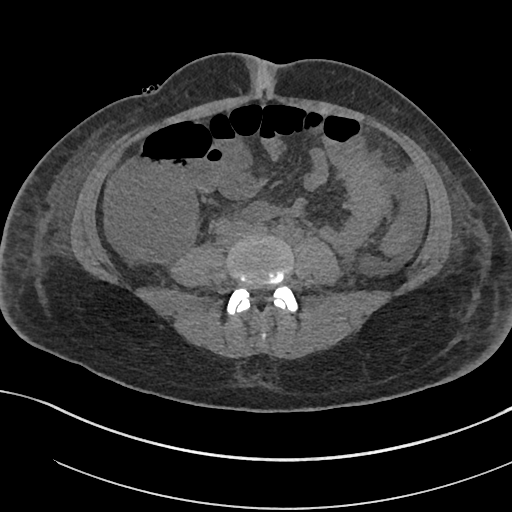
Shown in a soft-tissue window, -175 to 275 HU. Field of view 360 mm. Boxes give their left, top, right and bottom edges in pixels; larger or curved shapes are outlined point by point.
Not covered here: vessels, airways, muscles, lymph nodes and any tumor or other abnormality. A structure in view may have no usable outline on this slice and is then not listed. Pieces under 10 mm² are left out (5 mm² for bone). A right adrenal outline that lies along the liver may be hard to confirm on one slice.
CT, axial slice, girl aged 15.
Structures:
[{"structure": "small intestine", "location": ["outline (254, 102) (298, 106) (362, 122) (361, 149) (382, 174) (388, 203) (379, 223) (363, 241) (354, 259) (343, 259) (297, 217) (279, 215) (256, 222) (240, 215) (256, 200) (290, 208) (296, 198) (304, 198) (309, 201) (305, 218) (311, 224) (341, 230) (351, 214) (344, 206) (347, 191) (336, 169) (332, 165) (328, 167) (326, 182) (315, 191) (307, 191) (303, 186) (303, 177) (314, 166) (308, 151) (313, 147) (324, 148) (320, 135) (295, 132) (284, 137) (283, 142) (289, 152) (278, 162) (270, 159) (255, 136) (247, 137) (254, 160) (250, 171) (269, 178) (264, 187) (247, 201) (232, 201) (218, 191) (200, 193) (196, 190) (191, 168) (207, 157) (214, 143) (208, 119) (224, 110)"]},
{"structure": "large intestine", "location": ["outline (183, 120) (200, 121) (212, 137) (206, 155) (190, 166) (198, 205) (197, 238) (185, 254) (168, 265) (127, 263) (114, 251) (106, 236) (106, 181) (116, 168) (138, 151) (148, 134)", "left=380, top=222, right=410, bottom=257"]},
{"structure": "bones", "location": ["outline (254, 234) (273, 236) (288, 245) (293, 257) (293, 265) (288, 277) (276, 284) (265, 283) (260, 286) (253, 286) (246, 285) (238, 277) (232, 275) (227, 262) (230, 249) (246, 236)", "left=228, top=289, right=249, bottom=314", "left=274, top=286, right=297, bottom=311"]},
{"structure": "skin surface", "location": ["outline (222, 52) (248, 54) (278, 63) (320, 58) (360, 68) (408, 98) (461, 151) (510, 221) (511, 228) (511, 330) (480, 365) (452, 381) (364, 405) (296, 413) (211, 409) (141, 393) (109, 381) (31, 345) (1, 317) (1, 226) (20, 187) (40, 159) (63, 136) (101, 108) (135, 94) (154, 94) (183, 66)"]}]